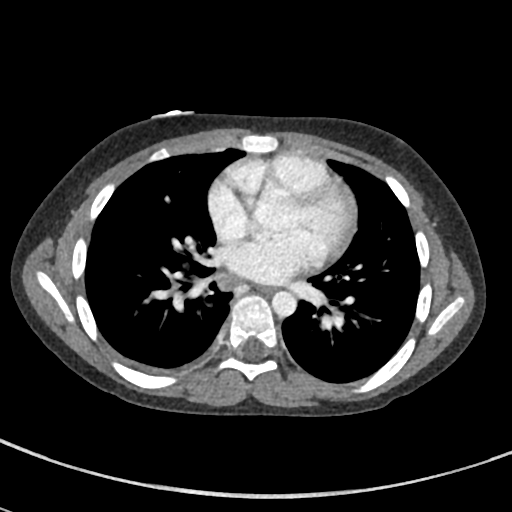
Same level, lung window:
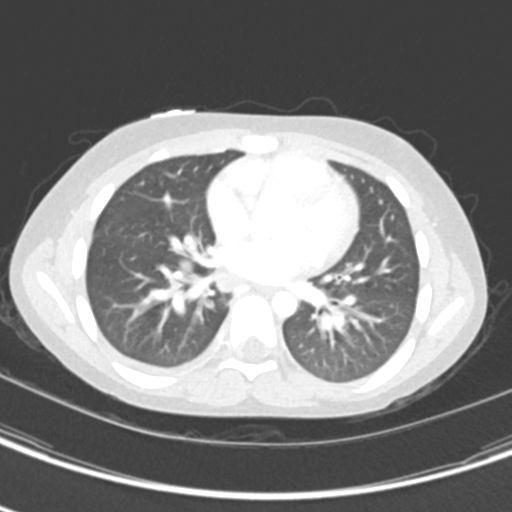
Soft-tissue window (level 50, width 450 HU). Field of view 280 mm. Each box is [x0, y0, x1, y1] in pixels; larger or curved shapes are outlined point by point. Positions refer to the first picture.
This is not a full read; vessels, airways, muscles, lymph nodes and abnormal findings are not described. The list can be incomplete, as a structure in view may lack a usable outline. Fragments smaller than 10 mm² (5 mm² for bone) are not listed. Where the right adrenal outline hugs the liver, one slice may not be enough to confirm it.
Pediatric CT, axial slice, male aged 6, contrast given.
Anatomy:
- Right lung: outline 227,150 238,150 241,156 224,166 205,192 214,242 204,247 200,239 191,233 182,240 172,235 169,238 170,248 184,259 175,270 164,265 158,267 166,278 166,285 151,289 135,307 131,317 134,318 153,302 168,302 157,327 159,331 171,308 183,314 187,302 196,300 194,313 202,320 202,307 214,306 209,298 216,291 230,296 226,302 227,314 209,344 188,361 163,367 129,357 103,335 86,291 86,261 96,221 118,188 145,166 176,156 217,154; [192, 263, 208, 275]; 58.8 cm²
- Heart: outline 268,153 297,153 313,158 332,170 352,195 356,210 353,235 331,264 312,275 283,278 255,273 229,253 214,228 208,197 215,180 236,161; 44.1 cm²
- Spinal canal: [240, 336, 264, 361]
- Esophagus: [250, 285, 275, 298]
- Left lung: outline 332,159 364,168 388,185 410,218 421,269 415,316 402,345 371,375 344,384 322,381 301,369 288,353 280,328 282,321 302,299 317,306 325,305 327,310 322,316 325,326 341,320 340,312 328,305 323,293 308,280 343,252 356,225 354,198 329,167 328,161; 53.3 cm²
- Bones: outline 39,272 46,275 56,287 73,318 71,321 66,317 65,313 56,299 41,285 38,279; [72, 239, 86, 278]; outline 79,296 87,303 93,317 96,331 95,339 89,336 80,320 76,304 77,298; outline 108,185 112,185 113,190 100,211 95,217 92,218 90,216 90,211 93,201 96,196; outline 114,363 120,364 127,368 149,376 168,377 174,379 174,381 168,385 157,388 142,387 132,383 122,376 114,367; [151, 149, 168, 159]; outline 230,358 244,364 255,365 272,361 276,364 276,367 274,369 258,373 252,379 249,379 242,371 238,369 233,367 220,367 220,365 224,361; [230, 296, 275, 347]; [243, 136, 277, 152]; outline 411,339 414,341 413,349 405,363 397,372 389,379 372,389 367,391 357,391; [386, 177, 409, 206]; [416, 232, 429, 266]; [416, 285, 431, 321]; outline 459,297 463,299 463,302 458,307 457,310 435,333 430,334 429,330 437,317 442,311
- Skin surface: outline 170,111 341,118 369,124 408,144 434,170 455,198 469,225 481,261 485,307 479,327 463,352 437,376 382,407 361,413 317,417 203,415 152,409 103,391 72,371 39,339 18,308 11,286 11,265 16,246 43,199 90,149 120,128